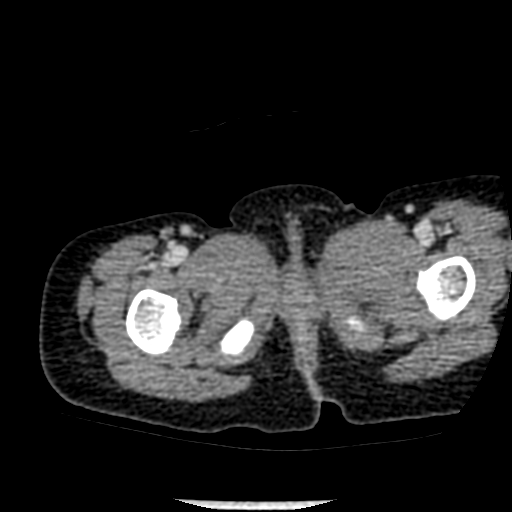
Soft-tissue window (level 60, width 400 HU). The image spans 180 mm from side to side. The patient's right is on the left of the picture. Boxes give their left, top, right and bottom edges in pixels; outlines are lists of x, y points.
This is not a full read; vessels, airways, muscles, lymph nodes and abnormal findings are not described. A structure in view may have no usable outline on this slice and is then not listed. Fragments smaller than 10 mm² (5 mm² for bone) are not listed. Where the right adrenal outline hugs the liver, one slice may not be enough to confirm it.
Axial CT, female, younger than 2 years, IV and oral contrast given.
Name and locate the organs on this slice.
Right proximal femur: outline (146, 290) (165, 295) (176, 302) (175, 308) (180, 323) (169, 347) (163, 351) (149, 351) (140, 346) (133, 339) (127, 326) (128, 313) (132, 302) (140, 292). Left proximal femur at left=417, top=257, right=474, bottom=317. Other bones at left=221, top=319, right=253, bottom=354. The skin surface is at outline (463, 175) (489, 178) (510, 203) (507, 209) (511, 239) (507, 300) (510, 309) (474, 387) (459, 406) (447, 413) (387, 423) (359, 423) (338, 415) (327, 415) (304, 429) (287, 433) (251, 430) (193, 433) (78, 407) (54, 389) (44, 372) (38, 327) (46, 276) (60, 251) (89, 230) (167, 212) (218, 218) (247, 195) (276, 185) (312, 185) (356, 204) (371, 204) (406, 186).